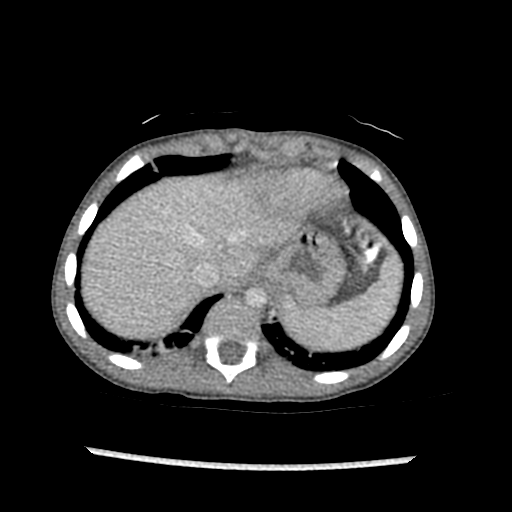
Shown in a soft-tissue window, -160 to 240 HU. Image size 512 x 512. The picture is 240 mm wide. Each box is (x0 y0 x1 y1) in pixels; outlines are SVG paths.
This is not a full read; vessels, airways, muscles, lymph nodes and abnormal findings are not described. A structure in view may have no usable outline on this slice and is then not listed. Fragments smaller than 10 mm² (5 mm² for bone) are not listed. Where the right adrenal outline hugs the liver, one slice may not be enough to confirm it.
Transverse CT slice, 2-year-old male, with intravenous and oral contrast.
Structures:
[{"structure": "right lung", "location": ["outline M78 300L80 301L83 309L88 316L106 333L117 339L120 343L117 348L107 347L91 335L78 309Z", "outline M224 155L226 156V160L219 167L207 169L198 173L161 175L131 192L103 217L96 220L98 211L104 201L112 191L129 176L145 166H149L152 172L157 174L160 173L156 159L163 156L205 158L208 156Z", "(185 299 213 331)"], "area": "about 6.7 cm² on this slice"},
{"structure": "liver", "location": ["outline M226 171L242 173L269 205L297 218L304 227L267 251L242 287L204 293L168 334L137 341L106 329L88 311L81 289L84 255L96 228L122 202L158 180Z"], "area": "about 51.9 cm² on this slice"},
{"structure": "spinal canal", "location": ["outline M230 337L239 339L245 349L243 355L235 360L224 359L218 353V347L220 343L226 338Z"]},
{"structure": "spleen", "location": ["outline M389 248L400 256L403 281L395 309L376 335L355 347L316 350L288 332L281 308V299L286 291L311 307H330L345 302L362 294L378 278Z"], "area": "about 13.0 cm² on this slice"},
{"structure": "heart", "location": ["outline M291 167H308L323 172L333 173L345 185L346 191L313 211L307 213L302 212L298 209L284 185V172Z"], "area": "about 4.5 cm² on this slice"},
{"structure": "left lung", "location": ["outline M342 162L353 166L378 186L393 205L401 226V235L411 253V283L403 319L383 348L362 363L349 365L344 361L342 367H335L327 361L328 358L337 354L357 353L365 346H372L387 331L400 308L406 282V263L402 254L378 224L353 203L351 188L338 169Z"], "area": "about 8.0 cm² on this slice"},
{"structure": "skeleton", "location": ["(65 254 76 284)", "(66 304 85 336)", "(78 204 97 233)", "(110 355 140 369)", "(117 155 143 180)", "outline M209 338H217L215 345L219 361L223 365L230 366L239 365L242 362L248 349L254 344V364L238 372L230 381H228L225 376L207 360L208 350L206 346V340Z", "(316 372 346 383)", "(373 173 380 180)", "(383 326 408 357)", "(402 216 416 245)", "(411 273 422 306)"]},
{"structure": "outer skin contour", "location": ["outline M206 128L298 130L324 134L363 148L393 174L421 230L434 287L429 327L417 348L395 370L364 389L314 403L206 401L141 393L120 387L93 371L68 345L54 317L52 281L62 242L82 200L103 171L130 148L161 136Z"]}]